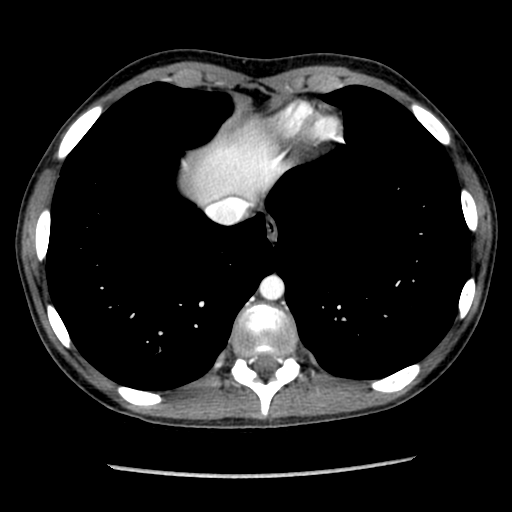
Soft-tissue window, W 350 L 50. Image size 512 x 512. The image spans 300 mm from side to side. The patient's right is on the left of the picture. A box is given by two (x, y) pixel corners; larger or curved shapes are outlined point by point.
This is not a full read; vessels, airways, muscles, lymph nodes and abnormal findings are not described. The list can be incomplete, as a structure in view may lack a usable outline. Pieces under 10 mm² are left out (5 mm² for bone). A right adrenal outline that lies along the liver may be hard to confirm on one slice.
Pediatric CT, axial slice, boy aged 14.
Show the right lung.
Outline (155, 82) (185, 90) (218, 92) (228, 97) (231, 109) (210, 137) (181, 151) (173, 168) (170, 187) (178, 199) (193, 205) (220, 226) (235, 226) (262, 215) (265, 238) (273, 249) (273, 270) (259, 281) (240, 307) (225, 345) (203, 374) (167, 389) (140, 389) (110, 378) (80, 352) (52, 300) (46, 260) (52, 201) (69, 154) (109, 108) (134, 90).
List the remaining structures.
- Liver: outline (247, 124) (260, 127) (281, 144) (286, 153) (285, 169) (259, 197) (249, 200) (227, 194) (201, 203) (196, 197) (193, 184) (198, 162) (206, 150) (228, 130)
- Spinal canal: outline (262, 353) (272, 354) (279, 361) (277, 368) (267, 378) (260, 377) (252, 367) (252, 362) (254, 359) (259, 354)
- Heart: outline (297, 99) (314, 102) (332, 111) (341, 123) (342, 138) (337, 141) (326, 142) (316, 149) (303, 149) (284, 143) (263, 127) (270, 122) (270, 118) (274, 114)
- Left lung: outline (348, 86) (363, 86) (388, 96) (441, 145) (457, 180) (459, 204) (469, 237) (467, 276) (449, 328) (420, 359) (387, 375) (369, 379) (331, 373) (300, 338) (296, 319) (286, 300) (286, 284) (276, 269) (278, 224) (266, 208) (268, 196) (289, 170) (317, 162) (348, 144) (344, 138) (344, 109) (324, 98) with a hole (335, 315) (344, 315) (348, 320) (336, 325)
- Esophagus: (266, 216)-(276, 235)
- Bones: outline (45, 211) (49, 214) (49, 235) (47, 241) (47, 248) (44, 255) (40, 259) (36, 251) (35, 230) (40, 216); outline (49, 306) (53, 308) (57, 313) (67, 332) (69, 341) (66, 346) (58, 338) (50, 324) (48, 318); outline (96, 107) (98, 107) (100, 110) (96, 119) (75, 145) (65, 155) (60, 156) (60, 145) (68, 130) (81, 116); outline (123, 387) (155, 394) (159, 397) (160, 400) (157, 403) (150, 405) (133, 404) (125, 399) (119, 392) (119, 389); outline (239, 359) (243, 360) (246, 366) (255, 373) (255, 377) (252, 380) (264, 385) (277, 379) (275, 374) (276, 371) (283, 366) (284, 362) (287, 359) (292, 359) (299, 366) (297, 374) (291, 380) (282, 385) (271, 397) (267, 412) (265, 414) (261, 410) (261, 402) (259, 396) (250, 387) (240, 383) (232, 373) (232, 368); outline (262, 304) (275, 308) (280, 313) (275, 311) (273, 313) (276, 317) (274, 321) (274, 327) (262, 327) (259, 329) (254, 329) (251, 326) (251, 316) (253, 313) (249, 312) (248, 310) (254, 306); (258, 345)-(269, 350); outline (414, 365) (418, 367) (418, 372) (412, 380) (401, 389) (386, 392) (375, 389) (373, 387) (373, 384) (375, 382) (378, 382) (400, 370); outline (415, 105) (430, 113) (443, 126) (449, 137) (446, 143) (440, 141) (435, 137) (417, 118) (413, 110) (413, 107); outline (470, 280) (472, 280) (474, 284) (474, 295) (468, 310) (462, 317) (459, 307) (460, 296) (465, 284); outline (464, 191) (470, 195) (475, 204) (477, 222) (474, 229) (471, 229) (469, 227) (464, 216) (462, 208) (462, 193)
- Skin surface: outline (181, 48) (252, 58) (331, 52) (375, 60) (392, 68) (416, 87) (468, 145) (488, 181) (497, 216) (497, 245) (489, 290) (479, 321) (461, 352) (439, 377) (417, 395) (385, 411) (328, 423) (268, 430) (167, 427) (108, 409) (77, 386) (50, 356) (30, 315) (16, 261) (16, 225) (28, 182) (56, 133) (101, 84) (139, 58)